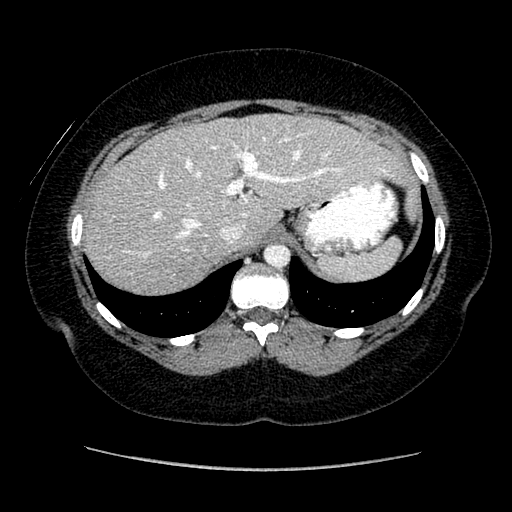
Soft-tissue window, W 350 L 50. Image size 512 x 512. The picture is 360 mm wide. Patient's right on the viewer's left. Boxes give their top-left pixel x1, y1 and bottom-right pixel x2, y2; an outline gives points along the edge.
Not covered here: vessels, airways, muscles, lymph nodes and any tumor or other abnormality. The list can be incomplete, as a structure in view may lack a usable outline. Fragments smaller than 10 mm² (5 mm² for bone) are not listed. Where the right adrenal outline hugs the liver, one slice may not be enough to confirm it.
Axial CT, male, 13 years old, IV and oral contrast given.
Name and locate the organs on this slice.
Liver at outline [260, 113, 287, 114, 342, 124, 392, 152, 415, 183, 417, 211, 413, 224, 405, 211, 405, 191, 381, 177, 366, 177, 298, 207, 284, 209, 281, 219, 260, 241, 221, 258, 181, 289, 144, 294, 109, 281, 94, 265, 85, 246, 87, 211, 106, 174, 127, 154, 164, 130, 221, 117, 240, 118]. The right lung is at outline [235, 262, 240, 265, 229, 282, 227, 298, 220, 313, 201, 329, 171, 337, 139, 331, 117, 317, 100, 300, 89, 271, 91, 268, 107, 285, 116, 290, 134, 296, 158, 298, 191, 290, 215, 272]. The spinal canal is at outline [260, 306, 267, 308, 270, 312, 269, 319, 263, 323, 255, 322, 250, 316, 252, 309]. The left lung is at outline [424, 196, 433, 217, 433, 246, 421, 282, 404, 305, 372, 323, 354, 327, 318, 323, 298, 308, 290, 288, 290, 265, 294, 258, 312, 276, 329, 284, 360, 284, 381, 278, 414, 251, 424, 226]. Stomach at outline [367, 179, 384, 182, 397, 197, 397, 216, 384, 238, 366, 250, 338, 253, 308, 250, 292, 227, 302, 209, 331, 192]. The spleen is at outline [391, 236, 396, 236, 400, 239, 402, 244, 401, 251, 392, 266, 375, 277, 354, 281, 341, 281, 328, 275, 317, 265, 318, 259, 323, 255, 340, 257, 347, 254, 368, 252, 380, 246]. The skeleton is at outline [77, 215, 81, 217, 82, 230, 80, 239, 75, 244, 72, 240, 71, 229, 74, 219]; outline [98, 303, 101, 304, 116, 319, 119, 324, 119, 327, 109, 322, 99, 312, 97, 308]; x1=170 y1=334 x2=193 y2=346; outline [255, 275, 267, 278, 271, 276, 274, 278, 279, 277, 285, 282, 287, 287, 287, 298, 281, 307, 271, 308, 266, 305, 240, 307, 236, 304, 232, 296, 233, 284, 235, 280, 241, 279, 245, 276]; outline [247, 322, 255, 322, 260, 326, 264, 326, 268, 323, 273, 323, 278, 327, 278, 329, 275, 332, 269, 332, 265, 337, 265, 340, 262, 345, 256, 334, 252, 330, 245, 330, 243, 328, 244, 324]; outline [345, 328, 361, 328, 362, 331, 358, 335, 350, 338, 343, 338, 335, 334, 337, 330]; x1=403 y1=290 x2=422 y2=314; outline [412, 154, 418, 157, 423, 164, 427, 172, 426, 181, 421, 179, 416, 173, 412, 163]; outline [437, 218, 441, 220, 444, 228, 443, 244, 439, 251, 436, 249]. The outer skin contour is at outline [248, 48, 293, 48, 318, 52, 360, 64, 394, 82, 417, 103, 462, 157, 477, 184, 489, 219, 491, 251, 487, 272, 469, 305, 461, 333, 443, 362, 398, 400, 369, 413, 318, 427, 296, 428, 275, 423, 199, 427, 149, 419, 125, 408, 87, 377, 42, 318, 31, 297, 26, 277, 26, 236, 40, 183, 53, 158, 79, 124, 110, 94, 146, 72, 192, 56].